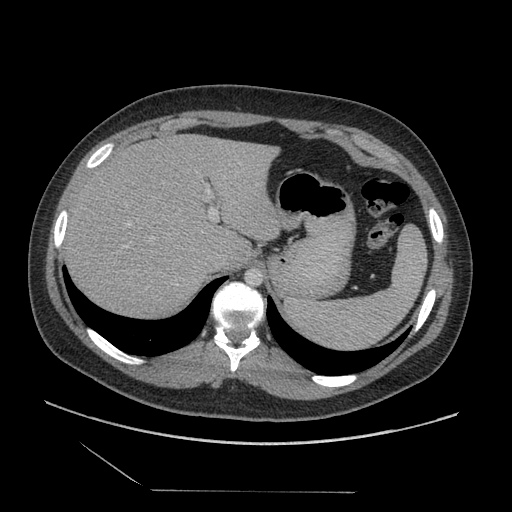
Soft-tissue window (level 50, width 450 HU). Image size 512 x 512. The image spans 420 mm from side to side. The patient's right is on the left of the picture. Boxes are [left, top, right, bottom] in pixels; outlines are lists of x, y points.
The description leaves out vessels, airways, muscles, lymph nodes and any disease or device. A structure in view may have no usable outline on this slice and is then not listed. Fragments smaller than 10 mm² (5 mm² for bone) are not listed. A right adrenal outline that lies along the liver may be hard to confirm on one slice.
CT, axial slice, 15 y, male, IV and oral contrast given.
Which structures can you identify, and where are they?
Liver at outline 183,134 279,148 264,181 265,195 279,221 279,232 266,240 249,237 250,255 245,263 212,274 184,303 165,315 140,318 116,313 87,296 68,270 63,248 70,200 78,186 122,148 145,140. The right lung is at outline 67,275 74,286 98,308 135,320 171,318 186,309 211,282 218,279 222,281 211,296 209,310 201,329 190,341 158,355 138,355 117,347 80,316 66,288. Spinal canal at outline 234,326 240,326 246,331 246,335 239,342 231,341 227,335 228,329. The stomach is at outline 299,171 311,172 327,183 342,187 355,211 349,278 341,290 329,297 280,297 273,287 264,259 285,251 306,235 300,223 291,230 286,229 275,205 280,182. Left lung: outline 270,301 282,320 296,334 327,350 359,352 379,348 398,339 401,339 401,341 390,353 364,369 338,375 318,373 297,361 276,340 266,314. Spleen: outline 406,223 414,224 421,233 427,251 427,265 413,304 391,331 367,348 335,349 309,339 293,327 284,309 284,298 334,301 358,298 388,288 392,281 398,238. The large intestine is at outline 369,177 388,181 402,181 411,188 411,195 407,203 399,205 392,210 393,212 404,213 405,216 402,224 385,245 376,249 371,249 366,244 368,232 375,219 366,211 365,201 359,194 360,184. The bones are at outline 63,211 66,213 66,228 63,239 61,243 57,246 54,240 54,228 58,217; outline 107,144 111,145 111,150 108,155 96,166 88,167 88,160 91,156 97,150; outline 88,330 95,332 127,356 131,358 136,358 141,361 138,363 129,363 110,355 100,348 92,340 88,333; outline 231,283 240,283 249,287 260,296 263,302 261,317 251,327 249,327 248,324 254,319 255,313 253,311 233,309 223,313 224,319 230,324 229,327 223,328 223,332 228,339 227,346 235,349 244,347 246,345 243,342 249,337 252,331 255,333 259,342 253,349 239,359 238,365 233,371 230,368 229,356 215,341 216,329 221,323 213,312 215,297 225,286; outline 314,376 354,376 355,378 350,383 345,385 324,386 317,383 313,379; outline 431,290 435,292 433,304 422,324 416,329 418,315 422,304; outline 431,209 434,210 437,214 442,225 443,235 440,241 437,241 432,234 429,221 429,213. The skin surface is at outline 206,84 262,86 352,100 396,118 424,143 439,166 463,219 472,263 471,290 461,329 449,354 431,375 390,399 348,415 305,423 249,423 187,417 146,407 79,373 49,349 38,330 30,304 28,247 34,217 50,180 72,149 115,112 157,92.